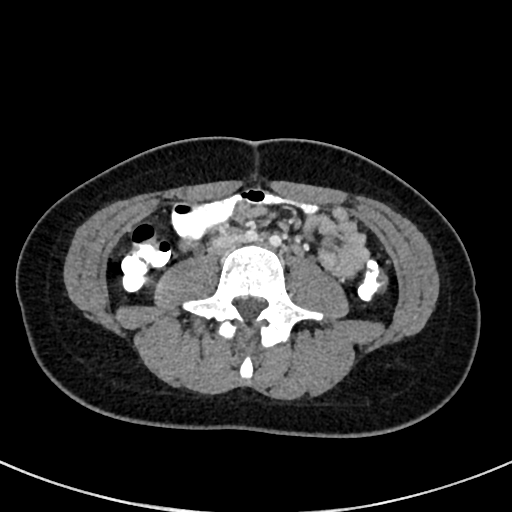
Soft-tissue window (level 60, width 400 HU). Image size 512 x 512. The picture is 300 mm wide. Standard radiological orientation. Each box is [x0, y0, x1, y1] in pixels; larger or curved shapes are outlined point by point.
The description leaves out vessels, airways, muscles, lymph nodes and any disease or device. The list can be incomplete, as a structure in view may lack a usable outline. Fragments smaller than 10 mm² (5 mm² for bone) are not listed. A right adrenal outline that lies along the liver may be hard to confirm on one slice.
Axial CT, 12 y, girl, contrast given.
Anatomy:
Large bowel: outline 143,221 153,223 169,239 172,255 169,262 155,273 144,289 130,293 121,284 120,260 128,247 130,231 135,225; outline 372,256 380,263 386,271 389,276 389,284 385,293 382,296 373,301 364,301 358,297 354,289 354,285 365,263
Small bowel: outline 254,187 295,202 345,209 355,220 358,230 367,235 365,246 370,254 357,274 346,282 321,265 315,244 302,229 304,210 288,203 271,204 268,209 275,216 270,219 253,217 240,223 222,221 205,232 197,247 184,252 179,250 178,235 171,222 171,210 177,202 213,202
Bone: outline 247,246 258,246 272,252 280,261 285,291 291,302 302,309 320,313 322,317 296,321 284,341 265,346 261,329 270,323 265,318 257,318 269,305 263,297 248,293 231,300 241,319 235,317 226,320 235,327 230,337 219,332 222,321 186,309 186,302 209,298 216,292 223,261 234,250; [240, 357, 252, 377]
Body surface (skin): outline 204,136 252,140 300,138 340,146 398,176 448,221 461,240 473,269 481,323 477,349 468,374 444,405 403,429 357,438 302,437 239,429 175,429 131,423 93,411 66,395 47,377 30,349 16,294 16,267 29,233 59,199 108,168 156,146